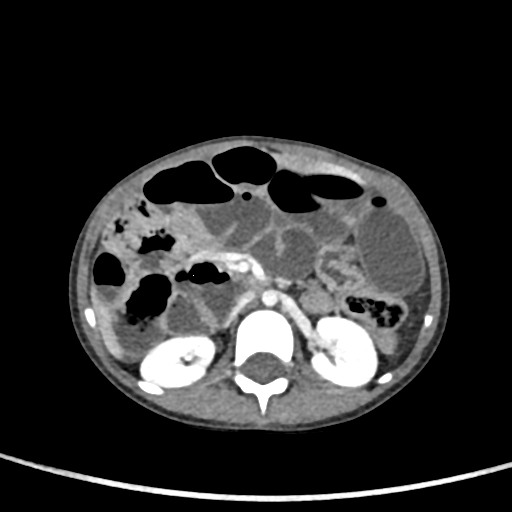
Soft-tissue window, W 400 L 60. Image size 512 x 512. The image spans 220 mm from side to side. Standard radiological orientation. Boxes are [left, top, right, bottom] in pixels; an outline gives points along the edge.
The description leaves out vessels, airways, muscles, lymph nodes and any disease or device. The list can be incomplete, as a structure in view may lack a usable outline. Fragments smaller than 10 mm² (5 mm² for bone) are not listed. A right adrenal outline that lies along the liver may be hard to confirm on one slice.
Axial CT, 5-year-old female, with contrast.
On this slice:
[{"structure": "spinal canal", "location": ["[245, 352, 281, 382]"]},
{"structure": "liver", "location": ["outline 91,293 95,295 107,312 120,354 119,357 112,355 107,350 104,344 90,299", "outline 275,152 282,152 302,156 343,166 355,173 358,176 358,178 355,179 337,173 316,172 299,167 286,165 276,158 274,154"]},
{"structure": "duodenum", "location": ["outline 206,260 223,262 229,265 244,281 241,296 226,320 218,327 190,296 177,287 173,278 174,273 180,267 192,262"]},
{"structure": "small intestine", "location": ["outline 241,144 256,144 268,149 283,166 343,176 375,188 413,228 427,268 423,284 416,292 407,295 369,288 349,288 336,293 329,290 316,273 295,280 278,276 269,279 249,253 205,251 180,264 171,279 216,330 204,334 171,335 154,345 138,363 123,363 110,314 89,282 90,259 106,219 133,187 156,170"]},
{"structure": "large intestine", "location": ["[298, 285, 335, 315]", "outline 350,291 374,292 401,298 406,303 408,313 396,329 398,341 394,353 390,355 382,353 369,329 354,317 346,315 340,310 338,297"]},
{"structure": "right kidney", "location": ["outline 182,336 208,337 215,345 215,352 207,366 206,374 195,383 182,387 165,387 146,381 139,370 142,360 162,342"]},
{"structure": "left kidney", "location": ["outline 324,316 338,316 355,322 371,338 377,354 377,367 373,377 365,384 357,387 343,387 325,379 312,367 311,358 316,352 325,354 332,361 335,360 332,348 320,337 316,328 317,321"]},
{"structure": "skeleton", "location": ["[85, 308, 95, 326]", "[138, 381, 162, 394]", "[234, 310, 293, 366]", "outline 238,373 261,385 267,384 278,378 284,378 287,381 287,385 283,391 269,396 267,399 265,410 262,412 257,396 252,392 245,392 237,384 235,377", "[380, 374, 390, 382]", "[426, 316, 431, 324]"]},
{"structure": "outer skin contour", "location": ["outline 260,139 290,139 316,144 396,175 410,188 429,217 447,266 447,318 439,343 422,369 397,393 367,413 307,433 207,430 182,425 150,411 120,391 94,364 77,336 69,306 69,275 78,237 90,213 112,187 134,172 203,143"]}]